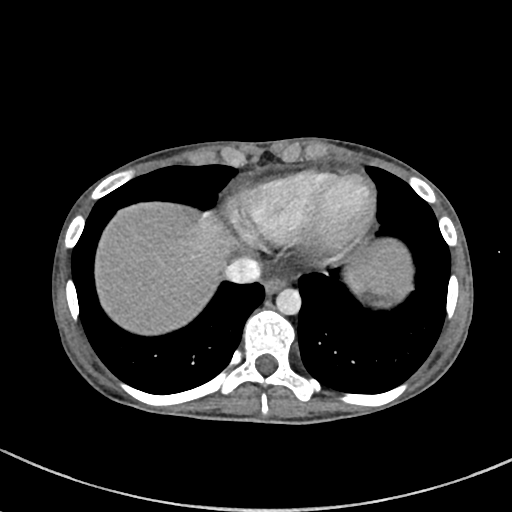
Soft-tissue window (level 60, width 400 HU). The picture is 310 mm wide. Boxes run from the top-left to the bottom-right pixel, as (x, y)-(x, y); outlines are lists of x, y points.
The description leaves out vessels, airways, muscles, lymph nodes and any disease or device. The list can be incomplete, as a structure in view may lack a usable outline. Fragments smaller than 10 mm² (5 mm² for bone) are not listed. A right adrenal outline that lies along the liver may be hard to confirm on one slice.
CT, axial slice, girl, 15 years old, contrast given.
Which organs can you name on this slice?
Spinal canal, right lung, left lung, heart, esophagus and liver.
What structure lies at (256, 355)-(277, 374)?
Spinal canal.
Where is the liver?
Outline (150, 202) (184, 206) (201, 213) (216, 212) (242, 250) (224, 264) (224, 277) (192, 318) (163, 333) (141, 334) (120, 325) (103, 307) (96, 286) (95, 259) (102, 235) (112, 219) (127, 207); outline (387, 239) (397, 240) (406, 248) (412, 267) (411, 286) (406, 295) (393, 305) (370, 305) (360, 300) (347, 284) (344, 273) (345, 263) (361, 245).
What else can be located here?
Right lung: outline (215, 164) (228, 166) (234, 174) (206, 209) (165, 199) (136, 201) (115, 210) (102, 227) (95, 246) (91, 273) (97, 303) (105, 315) (103, 318) (134, 336) (157, 338) (185, 328) (206, 309) (223, 282) (257, 283) (263, 288) (263, 298) (243, 323) (231, 358) (216, 375) (182, 391) (149, 393) (115, 375) (94, 350) (80, 317) (78, 292) (72, 276) (72, 253) (94, 205) (107, 194) (161, 168)
Left lung: outline (371, 166) (396, 176) (427, 203) (449, 251) (449, 278) (441, 330) (422, 363) (406, 379) (386, 391) (352, 393) (322, 383) (308, 371) (302, 360) (298, 341) (302, 296) (298, 283) (307, 274) (332, 278) (331, 272) (335, 271) (337, 281) (369, 312) (390, 313) (416, 289) (417, 266) (412, 250) (400, 237) (380, 232) (379, 191) (367, 171)
Heart: outline (300, 161) (352, 164) (371, 179) (375, 188) (375, 216) (370, 232) (344, 257) (324, 267) (305, 267) (254, 253) (242, 243) (218, 210) (220, 195) (239, 176) (267, 166)
Esophagus: (266, 278)-(286, 294)
Bones: (65, 216)-(83, 247); (66, 281)-(78, 318); outline (123, 172) (131, 173) (130, 177) (125, 182) (100, 197) (92, 197) (94, 190) (103, 181) (113, 175); outline (268, 310) (281, 316) (293, 330) (293, 339) (287, 353) (290, 369) (298, 376) (308, 381) (313, 379) (319, 384) (319, 389) (314, 389) (306, 401) (299, 399) (285, 385) (265, 381) (243, 381) (227, 393) (224, 393) (220, 386) (205, 395) (169, 405) (147, 404) (122, 387) (125, 385) (147, 394) (164, 396) (191, 390) (222, 373) (227, 377) (246, 361) (245, 334) (249, 320) with a hole (263, 353) (270, 353) (278, 361) (278, 368) (265, 380) (254, 365) (255, 359); (231, 351)-(240, 363); (261, 394)-(268, 413); outline (400, 386) (405, 386) (405, 388) (397, 397) (387, 403) (378, 406) (352, 404) (344, 401) (343, 399) (346, 395) (349, 394) (382, 394); outline (412, 178) (417, 178) (423, 181) (432, 190) (435, 200) (430, 202) (418, 194) (410, 183); (439, 217)-(456, 245); (447, 276)-(458, 317)
Skin surface: outline (298, 137) (342, 140) (382, 152) (428, 180) (452, 207) (469, 252) (473, 309) (465, 341) (449, 368) (421, 392) (385, 409) (358, 417) (304, 425) (217, 421) (153, 413) (119, 403) (95, 389) (68, 358) (58, 334) (52, 305) (52, 269) (58, 238) (78, 199) (114, 170) (161, 150) (202, 142) (260, 142)